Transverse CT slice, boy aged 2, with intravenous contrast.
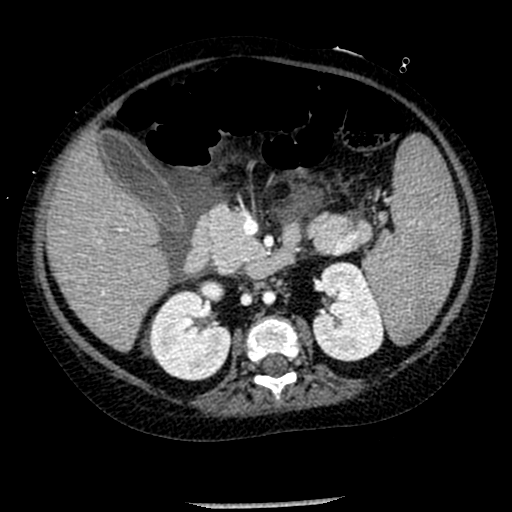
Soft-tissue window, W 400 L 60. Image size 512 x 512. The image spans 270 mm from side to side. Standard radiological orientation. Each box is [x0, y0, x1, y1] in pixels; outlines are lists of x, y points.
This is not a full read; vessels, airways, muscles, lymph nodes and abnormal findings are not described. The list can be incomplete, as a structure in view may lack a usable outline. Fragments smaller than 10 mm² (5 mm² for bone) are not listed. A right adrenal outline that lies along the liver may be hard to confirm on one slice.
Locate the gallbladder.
Outline 106,128 120,133 168,185 181,212 183,220 181,229 178,231 168,229 113,175 99,146 100,134; about 10.0 cm² on this slice.
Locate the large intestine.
Outline 243,60 314,68 357,79 395,101 405,114 405,126 395,141 366,152 348,147 327,124 315,121 306,121 289,132 265,130 249,136 235,136 218,129 221,137 216,145 209,148 211,161 204,166 184,168 168,165 149,151 145,137 151,129 157,128 156,122 140,131 131,131 116,118 114,110 136,90 146,89 157,81 172,87 190,74 215,70; about 52.5 cm² on this slice.
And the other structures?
Liver: outline 94,129 97,129 96,149 105,174 155,222 168,268 167,287 146,311 126,353 100,338 71,308 52,271 47,253 47,222 58,181 77,144; about 45.4 cm² on this slice
Right kidney: outline 180,291 195,293 202,305 195,315 186,310 176,316 191,321 177,329 178,336 182,337 193,330 197,338 202,338 204,332 221,327 230,334 229,349 223,364 214,374 200,380 186,380 169,374 157,361 150,344 150,331 156,314 173,294; [200, 280, 224, 301]; about 13.8 cm² on this slice
Duodenum: [184, 212, 210, 273]; about 3.1 cm² on this slice
Pancreas: outline 220,203 225,203 230,211 244,218 243,233 246,236 258,239 266,252 266,256 263,259 246,262 229,275 220,275 218,273 211,254 209,212 213,206; [305, 211, 372, 256]; about 12.7 cm² on this slice
Small intestine: outline 294,220 298,221 302,236 295,253 295,263 288,264 272,274 260,279 253,279 248,276 244,271 244,266 248,263 257,263 269,258 282,244 283,226; outline 307,123 316,123 329,127 334,141 327,157 315,166 302,169 283,171 268,166 260,155 262,141 268,136 279,133 290,134; about 11.3 cm² on this slice
Spinal canal: [260, 354, 288, 375]
Left kidney: outline 337,262 353,264 360,270 371,291 383,326 383,338 379,347 370,355 356,361 343,361 329,356 318,344 314,335 313,320 320,314 326,315 330,320 335,337 342,329 351,331 358,326 357,323 343,323 356,320 359,317 357,313 339,315 332,310 335,304 353,303 357,297 356,292 351,289 346,296 340,297 342,289 339,286 328,293 322,284 323,270; about 12.0 cm² on this slice
Spleen: outline 414,132 428,138 445,163 459,209 461,248 451,287 435,317 416,339 398,345 388,332 364,269 364,259 394,232 390,206 395,156 405,137; about 36.8 cm² on this slice
Skeleton: [248, 319, 297, 360]; outline 290,372 293,372 296,375 296,378 294,381 286,383 282,387 277,394 278,397 269,387 256,383 254,380 254,378 258,375 278,378
Outer skin contour: outline 235,35 274,38 307,48 344,49 397,74 451,125 483,177 493,207 497,234 497,266 489,306 469,350 453,374 429,398 404,413 363,425 230,441 185,442 149,435 116,421 92,403 62,370 30,317 18,276 18,225 34,174 58,135 98,91 138,62 186,42